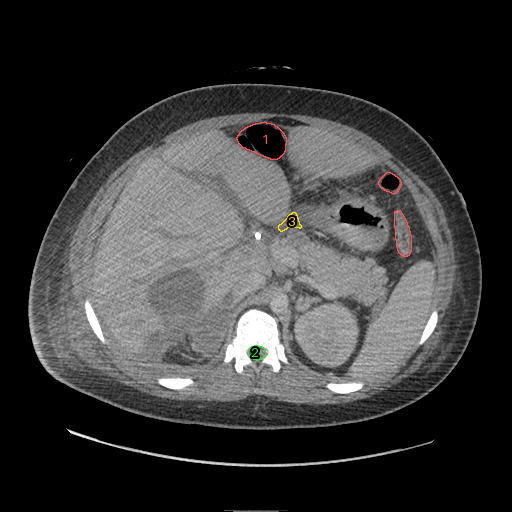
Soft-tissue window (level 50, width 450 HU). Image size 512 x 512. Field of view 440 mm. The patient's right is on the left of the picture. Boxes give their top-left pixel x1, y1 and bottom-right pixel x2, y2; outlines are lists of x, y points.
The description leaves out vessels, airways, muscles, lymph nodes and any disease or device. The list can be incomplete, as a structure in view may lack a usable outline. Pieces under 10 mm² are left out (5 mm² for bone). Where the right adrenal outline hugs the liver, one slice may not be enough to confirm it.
Axial CT image, boy, 15 years old, IV and oral contrast given.
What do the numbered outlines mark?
1: large intestine
2: spinal canal
3: duodenum
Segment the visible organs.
| Label | Position |
|---|---|
| Liver | outline [214, 129, 224, 132, 246, 152, 276, 162, 287, 180, 287, 211, 266, 236, 265, 249, 271, 273, 248, 270, 183, 334, 145, 359, 133, 359, 113, 343, 92, 303, 92, 264, 100, 234, 120, 194, 147, 156, 179, 136]; outline [299, 125, 312, 126, 331, 132, 373, 154, 379, 163, 345, 178, 331, 180, 305, 178, 287, 157, 288, 133] |
| Right adrenal gland | outline [230, 294, 232, 297, 232, 302, 229, 322, 225, 334, 212, 356, 206, 357, 201, 355, 191, 347, 189, 342, 189, 333] |
| Large intestine | outline [260, 122, 274, 124, 284, 133, 286, 137, 285, 151, 277, 159, 270, 159, 246, 149, 242, 147, 236, 139, 239, 132, 245, 127]; outline [386, 172, 394, 174, 401, 181, 401, 185, 398, 191, 395, 193, 391, 193, 384, 190, 378, 184, 379, 179]; outline [396, 210, 400, 210, 403, 214, 411, 235, 411, 251, 407, 256, 401, 255, 398, 252, 396, 246, 394, 227, 394, 211] |
| Spinal canal | outline [254, 345, 261, 346, 264, 348, 265, 355, 261, 359, 256, 360, 249, 356, 248, 349] |
| Duodenum | outline [292, 212, 296, 213, 301, 227, 288, 227, 280, 231, 278, 229, 278, 225] |
| Left adrenal gland | outline [298, 296, 306, 298, 320, 297, 321, 300, 319, 302, 313, 303, 305, 310, 299, 311, 295, 307, 295, 303, 297, 301] |
| Left kidney | outline [331, 302, 343, 304, 353, 313, 358, 325, 358, 336, 352, 353, 342, 364, 335, 367, 325, 367, 313, 362, 303, 351, 296, 340, 295, 325, 297, 320, 309, 310] |
| Stomach | outline [343, 193, 364, 198, 384, 213, 389, 234, 386, 242, 377, 251, 365, 251, 353, 247, 299, 219, 298, 214, 302, 210, 331, 204] |
| Pancreas | outline [308, 242, 318, 242, 363, 261, 367, 257, 372, 258, 379, 267, 384, 269, 387, 278, 384, 287, 387, 294, 383, 307, 375, 316, 372, 316, 370, 305, 362, 303, 351, 295, 341, 296, 330, 283, 318, 280, 301, 267, 299, 252, 302, 246] |
| Spleen | outline [421, 260, 428, 260, 433, 265, 434, 282, 427, 313, 416, 340, 381, 376, 371, 380, 359, 380, 349, 376, 347, 371, 364, 344, 369, 325, 383, 310, 401, 277] |
| Bones | outline [87, 301, 91, 306, 98, 321, 104, 338, 103, 341, 97, 336, 88, 321, 85, 311, 85, 303]; outline [162, 378, 188, 378, 192, 382, 182, 388, 174, 389, 162, 385, 159, 382]; outline [250, 310, 258, 310, 275, 320, 278, 341, 284, 348, 283, 353, 286, 359, 286, 362, 280, 359, 278, 360, 280, 367, 277, 371, 274, 371, 272, 366, 263, 360, 267, 355, 267, 349, 257, 344, 246, 350, 250, 362, 244, 365, 240, 372, 235, 368, 236, 359, 234, 357, 227, 362, 224, 360, 226, 348, 233, 342, 237, 335, 237, 325, 240, 318]; outline [330, 383, 360, 383, 362, 385, 359, 389, 355, 391, 339, 393, 331, 390, 327, 386]; outline [433, 312, 435, 312, 437, 315, 437, 321, 435, 326, 426, 339, 420, 343, 424, 328] |
| Skin surface | outline [235, 83, 318, 88, 381, 106, 429, 142, 459, 190, 475, 232, 481, 261, 481, 297, 477, 318, 465, 350, 453, 369, 435, 388, 413, 403, 366, 421, 326, 427, 230, 429, 188, 425, 132, 413, 91, 397, 53, 377, 38, 359, 28, 325, 30, 281, 46, 229, 72, 182, 123, 124, 149, 106, 185, 90] |